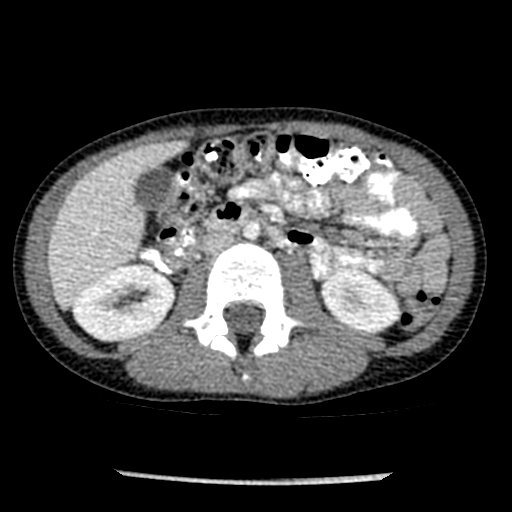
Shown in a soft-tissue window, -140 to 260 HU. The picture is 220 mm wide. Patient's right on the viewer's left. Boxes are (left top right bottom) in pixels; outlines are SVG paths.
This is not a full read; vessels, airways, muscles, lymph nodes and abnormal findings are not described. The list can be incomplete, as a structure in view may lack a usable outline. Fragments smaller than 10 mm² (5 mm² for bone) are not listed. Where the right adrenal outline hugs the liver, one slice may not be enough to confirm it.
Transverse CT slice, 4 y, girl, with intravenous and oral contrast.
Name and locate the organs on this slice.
| Organ or tissue | Where |
|---|---|
| Liver | outline M182 140L187 143L184 149L142 171L133 183V202L144 212L136 257L95 277L63 311L51 285L48 245L58 213L71 190L90 171L119 154L140 146Z |
| Gallbladder | (134 167 174 209) |
| Duodenum | outline M232 198L248 202L262 213L275 228L298 226L317 232L322 239L319 250L309 257H294L273 243L257 218H251L223 248L213 253H206L204 251L206 219L218 204Z |
| Small intestine | outline M386 168L405 170L415 178L441 214L442 227L450 243L443 291L424 285L402 294L386 279L354 266L339 267L323 279H317L311 262L323 254L326 246V237L320 226L340 228V225L294 215L274 203L253 201L228 192L240 180L251 177L295 173L316 187L352 182L372 169Z |
| Large intestine | outline M234 131L305 132L354 140L388 154L393 162L388 166L367 167L344 182L314 184L295 170L249 175L229 186L203 213L202 255L192 270L167 274L148 265L141 257V249L150 244L159 232L155 219L177 191L180 154L194 144Z; (399 288 442 332) |
| Right kidney | outline M131 264H143L164 276L174 289L173 302L153 330L125 339L102 341L86 332L76 321L74 300L98 277Z |
| Left kidney | outline M342 268L361 270L393 293L396 316L389 326L377 330H363L335 318L328 311L323 298V284L329 276Z |
| Bones | outline M237 244L258 246L277 263L284 313L296 323L289 330L287 343L279 346L276 352L261 355L254 352L264 337L261 326L266 310L260 302L252 299L229 301L222 309L227 328L225 337L235 349L234 356L212 349L209 344L205 346L198 339L195 328L185 325L187 320L197 319L204 313L208 279L214 266L212 261L222 250Z |
| Skin surface | outline M270 106L322 108L370 120L422 142L457 173L475 204L486 245L483 292L474 318L458 345L438 364L411 379L306 406L237 401H147L98 387L61 365L29 329L16 298L13 280V249L18 226L42 180L58 163L85 144L153 117L200 108Z |